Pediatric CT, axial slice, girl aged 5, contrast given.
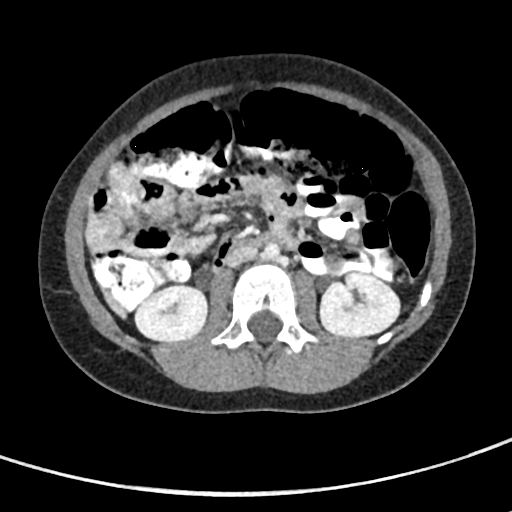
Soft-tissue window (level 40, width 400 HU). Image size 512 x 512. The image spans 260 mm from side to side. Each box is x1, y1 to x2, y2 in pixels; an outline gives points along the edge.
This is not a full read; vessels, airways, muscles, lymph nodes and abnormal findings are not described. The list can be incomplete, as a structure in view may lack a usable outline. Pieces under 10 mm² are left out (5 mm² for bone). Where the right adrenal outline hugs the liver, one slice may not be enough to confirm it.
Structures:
- Small bowel: outline [116, 163, 136, 176, 160, 180, 183, 190, 196, 189, 245, 166, 264, 165, 290, 180, 317, 174, 329, 180, 348, 174, 363, 176, 373, 192, 389, 200, 383, 224, 387, 245, 398, 261, 400, 271, 393, 281, 363, 269, 349, 269, 334, 277, 314, 275, 305, 269, 299, 257, 280, 247, 263, 210, 256, 203, 241, 200, 214, 203, 194, 219, 191, 224, 194, 234, 216, 234, 210, 247, 199, 255, 192, 256, 175, 249, 157, 255, 139, 255, 120, 246, 90, 251, 84, 238, 89, 199, 101, 177]
- Large bowel: outline [115, 248, 141, 258, 157, 258, 169, 252, 175, 252, 187, 261, 192, 275, 186, 281, 171, 282, 154, 289, 129, 312, 112, 293, 98, 284, 91, 267, 90, 259, 93, 254]; outline [267, 85, 286, 85, 362, 110, 388, 124, 409, 147, 416, 166, 413, 188, 426, 200, 432, 214, 427, 262, 413, 283, 410, 283, 405, 267, 390, 246, 384, 219, 392, 201, 388, 195, 375, 191, 364, 174, 348, 172, 331, 178, 314, 172, 288, 177, 237, 149, 221, 174, 199, 185, 184, 187, 162, 177, 140, 175, 121, 156, 122, 147, 135, 132, 184, 104, 208, 98, 228, 106, 243, 92]
- Liver: x1=103 y1=290 x2=125 y2=318
- Right kidney: outline [175, 285, 191, 286, 205, 296, 208, 310, 202, 328, 193, 336, 180, 341, 153, 340, 144, 336, 135, 324, 136, 309, 150, 295]
- Duodenum: outline [266, 231, 269, 232, 271, 239, 266, 240, 264, 245, 238, 245, 225, 257, 225, 263, 223, 266, 214, 267, 212, 265, 211, 260, 217, 252, 220, 240, 224, 234, 227, 233, 239, 239, 248, 236, 256, 236]
- Vertebral canal: x1=247 y1=309 x2=283 y2=340
- Left kidney: outline [351, 271, 369, 274, 382, 280, 400, 300, 400, 309, 395, 320, 372, 335, 339, 336, 328, 331, 320, 319, 319, 308, 323, 292, 334, 281, 343, 280, 346, 273]
- Bone: outline [263, 265, 279, 268, 289, 280, 297, 321, 311, 337, 298, 350, 294, 350, 279, 338, 283, 322, 275, 312, 266, 307, 257, 310, 248, 318, 247, 328, 251, 335, 248, 341, 235, 347, 215, 341, 232, 320, 234, 292, 241, 276, 249, 269]; x1=377 y1=334 x2=389 y2=343; x1=422 y1=287 x2=430 y2=301
- Body surface (skin): outline [253, 52, 316, 55, 346, 64, 373, 78, 401, 99, 430, 128, 451, 156, 467, 187, 475, 222, 475, 259, 465, 306, 451, 335, 430, 365, 412, 382, 385, 397, 321, 413, 197, 413, 159, 407, 119, 395, 90, 378, 67, 356, 48, 323, 38, 280, 40, 228, 50, 194, 73, 157, 120, 104, 154, 78, 204, 58]